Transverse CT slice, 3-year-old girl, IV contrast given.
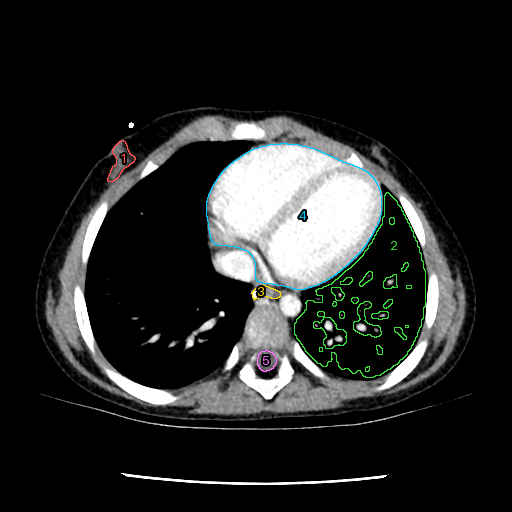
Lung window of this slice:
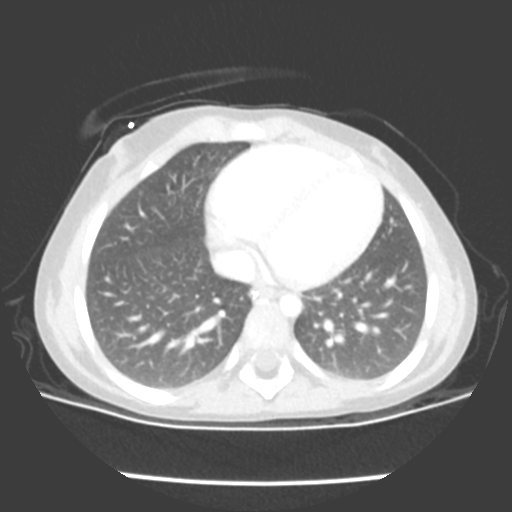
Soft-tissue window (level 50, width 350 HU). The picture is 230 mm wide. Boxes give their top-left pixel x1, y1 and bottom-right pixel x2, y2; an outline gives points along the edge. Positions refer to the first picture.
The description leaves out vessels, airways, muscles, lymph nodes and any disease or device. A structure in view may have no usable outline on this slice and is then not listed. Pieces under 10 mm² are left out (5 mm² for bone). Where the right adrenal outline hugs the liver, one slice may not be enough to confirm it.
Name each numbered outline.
1: nipple region of the right breast
2: left lung
3: esophagus
4: heart
5: spinal canal
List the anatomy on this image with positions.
[{"structure": "spinal canal", "location": ["x1=257 y1=350 x2=276 y2=371"]},
{"structure": "right lung", "location": ["outline [200, 142, 245, 142, 248, 145, 221, 167, 209, 184, 201, 222, 203, 243, 213, 271, 223, 278, 246, 284, 251, 306, 236, 341, 212, 369, 179, 385, 147, 384, 122, 372, 106, 356, 94, 334, 86, 302, 88, 265, 98, 233, 115, 206, 175, 154] with a hole [219, 309, 226, 312, 226, 317, 218, 327, 201, 335, 209, 338, 207, 342, 197, 344, 183, 354, 178, 347, 165, 349, 172, 338, 184, 335] with a hole [160, 329, 164, 334, 158, 342, 140, 348, 135, 346]"], "area": "about 51.2 cm² on this slice"},
{"structure": "left lung", "location": ["outline [386, 192, 401, 207, 417, 241, 425, 270, 425, 306, 421, 326, 407, 354, 380, 375, 365, 377, 359, 370, 352, 373, 347, 368, 341, 369, 333, 352, 326, 366, 317, 363, 296, 338, 294, 323, 306, 308, 307, 300, 322, 301, 322, 296, 315, 290, 330, 284, 368, 247, 382, 223] with a hole [394, 274, 397, 286, 385, 288, 383, 282] with a hole [365, 301, 371, 305, 364, 309, 364, 320, 380, 328, 381, 333, 375, 337, 353, 328, 353, 323, 360, 319, 357, 308] with a hole [324, 317, 329, 317, 337, 329, 346, 333, 346, 341, 342, 345, 325, 347, 324, 330, 313, 326, 315, 321, 319, 323]"], "area": "about 24.6 cm² on this slice"},
{"structure": "heart", "location": ["outline [280, 143, 314, 148, 362, 168, 375, 179, 381, 195, 379, 221, 361, 251, 335, 275, 304, 289, 256, 281, 252, 256, 238, 247, 213, 243, 208, 229, 206, 201, 220, 173, 246, 152]"], "area": "about 38.1 cm² on this slice"},
{"structure": "esophagus", "location": ["x1=251 y1=284 x2=280 y2=299"]},
{"structure": "nipple region of the right breast", "location": ["outline [121, 140, 125, 141, 129, 152, 135, 157, 135, 159, 132, 163, 122, 170, 115, 180, 108, 181, 107, 178, 110, 170, 112, 166, 116, 163, 116, 158, 112, 153, 112, 149]"], "area": "about 1.2 cm² on this slice"},
{"structure": "nipple region of the left breast", "location": ["x1=371 y1=141 x2=388 y2=167"]},
{"structure": "skeleton", "location": ["outline [77, 287, 79, 288, 85, 302, 85, 307, 93, 338, 93, 350, 86, 343, 78, 326, 74, 307, 74, 293]", "outline [104, 203, 106, 205, 105, 214, 95, 235, 87, 258, 84, 261, 82, 257, 82, 248, 87, 227, 98, 208]", "outline [107, 370, 115, 372, 137, 384, 166, 392, 175, 399, 164, 404, 154, 404, 140, 399, 128, 393, 118, 385, 109, 376, 106, 371]", "x1=142 y1=161 x2=156 y2=175", "x1=227 y1=347 x2=238 y2=368", "x1=233 y1=124 x2=264 y2=138", "outline [285, 357, 293, 372, 291, 374, 290, 380, 276, 391, 270, 398, 264, 397, 257, 390, 245, 383, 240, 377, 240, 371, 245, 365, 248, 364, 253, 370, 255, 377, 257, 379, 266, 381, 276, 380, 279, 377, 279, 370, 282, 364, 282, 360]", "outline [295, 344, 299, 346, 302, 352, 322, 375, 320, 376, 315, 374, 295, 357]", "x1=347 y1=153 x2=361 y2=166", "outline [424, 341, 426, 344, 424, 351, 412, 370, 393, 385, 382, 389, 379, 388, 386, 382, 392, 372, 413, 350, 421, 342]", "x1=400 y1=196 x2=425 y2=244", "x1=426 y1=275 x2=438 y2=326"]},
{"structure": "outer skin contour", "location": ["outline [200, 107, 287, 110, 325, 118, 373, 138, 413, 172, 459, 241, 475, 292, 475, 316, 467, 343, 456, 363, 438, 382, 405, 401, 367, 412, 260, 422, 183, 421, 153, 417, 108, 403, 81, 388, 62, 370, 48, 350, 36, 318, 40, 267, 61, 218, 90, 170, 120, 140, 155, 118]"]}]